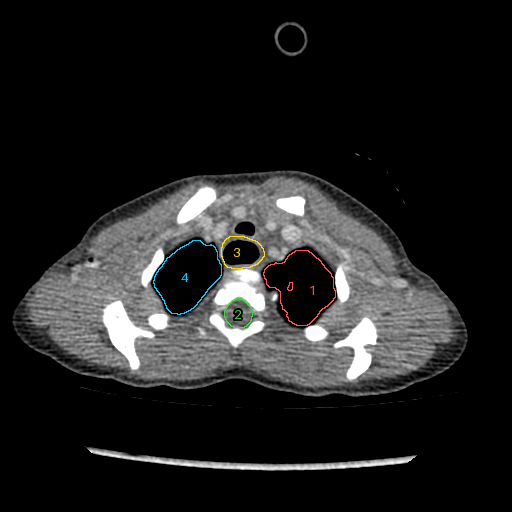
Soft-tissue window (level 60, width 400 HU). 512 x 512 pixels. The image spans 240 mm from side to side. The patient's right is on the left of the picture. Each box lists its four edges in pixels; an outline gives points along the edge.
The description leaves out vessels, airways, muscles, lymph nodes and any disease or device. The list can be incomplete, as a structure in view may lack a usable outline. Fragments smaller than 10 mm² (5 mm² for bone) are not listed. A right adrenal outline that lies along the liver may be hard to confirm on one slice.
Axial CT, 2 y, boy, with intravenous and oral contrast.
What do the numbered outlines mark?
1: left lung
2: spinal canal
3: esophagus
4: right lung
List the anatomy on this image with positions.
Spinal canal at left=224, top=298, right=253, bottom=327. Right lung at outline (192, 240) (200, 240) (206, 245) (211, 244) (215, 247) (217, 258) (221, 264) (221, 275) (193, 308) (180, 314) (171, 313) (154, 287) (154, 276) (167, 257); 7.5 cm². The left lung is at outline (295, 250) (311, 252) (333, 277) (335, 297) (307, 325) (296, 325) (288, 320) (287, 313) (282, 309) (280, 303) (280, 292) (274, 287) (269, 287) (263, 275) (268, 265) (283, 262); 7.9 cm². Esophagus at left=221, top=236, right=264, bottom=268; 2.6 cm². The bones are at outline (116, 301) (120, 301) (122, 303) (128, 319) (135, 327) (149, 331) (153, 334) (152, 337) (140, 335) (134, 338) (134, 350) (139, 361) (139, 365) (135, 369) (130, 366) (129, 360) (112, 343) (109, 337) (108, 328) (103, 321) (104, 310) (108, 305); left=141, top=250, right=163, bottom=285; left=149, top=313, right=166, bottom=329; outline (206, 187) (214, 190) (215, 199) (195, 217) (184, 222) (179, 222) (177, 220) (177, 217) (184, 204) (201, 188); outline (213, 314) (219, 315) (224, 321) (224, 327) (229, 330) (238, 329) (244, 331) (254, 321) (260, 321) (263, 323) (263, 325) (257, 332) (248, 335) (235, 346) (210, 321) (209, 319); outline (240, 269) (252, 270) (258, 274) (258, 278) (255, 281) (249, 280) (245, 282) (251, 287) (255, 288) (255, 292) (257, 294) (260, 293) (263, 295) (263, 309) (256, 310) (242, 297) (235, 297) (227, 304) (223, 305) (216, 303) (215, 298) (217, 293) (221, 289) (225, 289) (225, 285) (227, 283) (243, 281) (240, 278) (240, 275) (238, 273) (235, 273) (237, 270); left=276, top=196, right=304, bottom=215; left=306, top=325, right=326, bottom=341; outline (365, 317) (368, 318) (374, 325) (376, 330) (376, 342) (374, 344) (368, 343) (363, 345) (365, 351) (371, 356) (370, 364) (363, 372) (356, 377) (350, 379) (347, 377) (347, 371) (353, 361) (355, 350) (352, 346) (349, 345) (336, 347) (334, 344) (341, 340) (344, 340); left=335, top=266, right=349, bottom=301. The skin surface is at outline (266, 170) (293, 170) (317, 176) (360, 201) (391, 228) (409, 257) (444, 291) (461, 316) (466, 340) (461, 354) (449, 367) (405, 389) (368, 397) (310, 397) (237, 380) (195, 389) (142, 388) (76, 373) (36, 351) (20, 337) (14, 324) (14, 314) (23, 296) (101, 216) (146, 192) (189, 176).